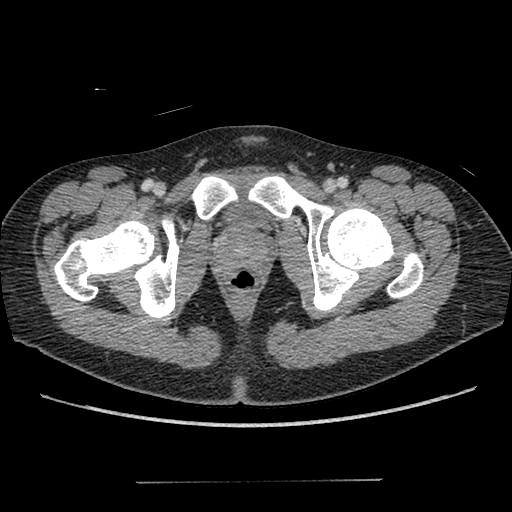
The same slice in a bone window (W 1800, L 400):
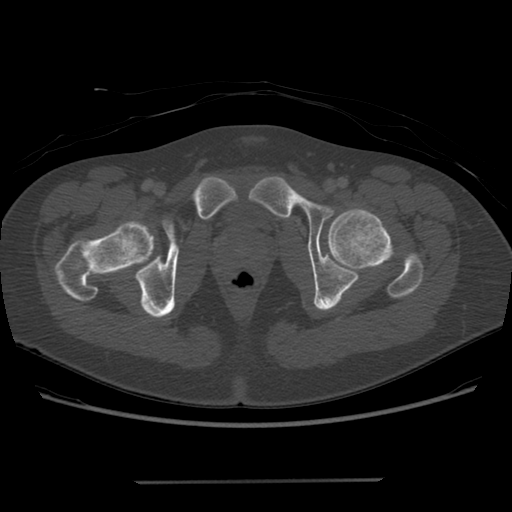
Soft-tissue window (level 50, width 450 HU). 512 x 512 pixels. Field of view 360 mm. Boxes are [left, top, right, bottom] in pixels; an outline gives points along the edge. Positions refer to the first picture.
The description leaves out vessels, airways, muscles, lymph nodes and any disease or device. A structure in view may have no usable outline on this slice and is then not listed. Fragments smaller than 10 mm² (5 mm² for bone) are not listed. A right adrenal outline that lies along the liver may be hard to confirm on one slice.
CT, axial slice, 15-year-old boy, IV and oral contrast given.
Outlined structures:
[{"structure": "urinary bladder", "location": ["outline 237,202 250,202 264,209 273,220 273,230 270,231 260,229 241,223 230,223 224,225 222,222 222,215 224,210 231,204"]},
{"structure": "rectum", "location": ["outline 239,263 247,264 252,267 257,273 258,284 252,292 238,293 228,285 228,274 230,270 236,264"]},
{"structure": "prostate", "location": ["outline 233,227 255,230 266,235 273,247 269,261 263,265 258,265 239,259 224,267 218,268 213,258 212,250 214,242 222,233"]},
{"structure": "right proximal femur", "location": ["outline 128,222 138,222 151,233 153,246 149,255 133,265 90,274 86,281 98,289 92,299 80,301 69,295 62,288 55,274 55,267 69,246 79,239 91,241 101,238"]},
{"structure": "left proximal femur", "location": ["outline 355,208 366,210 375,215 389,235 392,253 379,264 352,268 337,261 330,252 328,239 330,224 343,212", "outline 411,253 415,253 421,261 421,281 418,286 411,292 399,297 391,297 386,288 404,270 406,266 406,258"]},
{"structure": "other bones", "location": ["outline 163,220 168,220 173,226 175,243 179,252 176,267 174,308 168,314 156,318 142,309 140,304 141,290 134,276 142,266 148,264 158,255 162,262 166,261 170,241 162,224", "outline 208,176 218,177 226,181 234,189 237,198 224,204 210,218 202,219 197,213 193,194 198,184", "outline 269,176 282,178 307,200 333,210 333,214 322,224 320,250 323,255 328,252 340,264 355,269 358,278 342,294 341,299 328,310 320,310 313,303 313,272 307,250 310,226 303,208 295,204 289,217 282,218 261,203 248,198 250,190 261,179"]},
{"structure": "skin surface", "location": ["outline 254,125 278,126 331,144 412,160 461,185 510,242 510,295 499,324 390,381 337,399 293,407 196,407 176,403 93,379 17,340 1,295 1,221 30,185 52,170 73,162 142,152 211,128"]}]